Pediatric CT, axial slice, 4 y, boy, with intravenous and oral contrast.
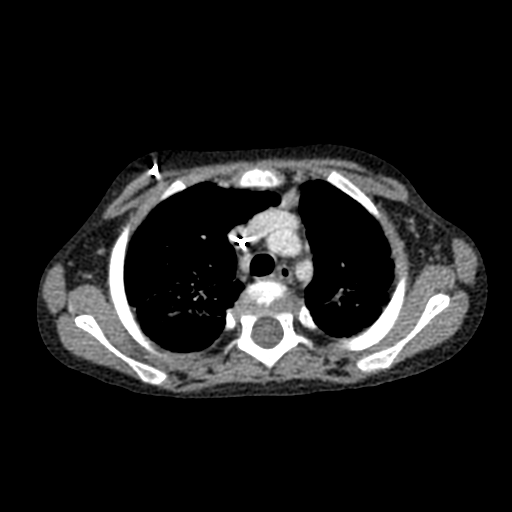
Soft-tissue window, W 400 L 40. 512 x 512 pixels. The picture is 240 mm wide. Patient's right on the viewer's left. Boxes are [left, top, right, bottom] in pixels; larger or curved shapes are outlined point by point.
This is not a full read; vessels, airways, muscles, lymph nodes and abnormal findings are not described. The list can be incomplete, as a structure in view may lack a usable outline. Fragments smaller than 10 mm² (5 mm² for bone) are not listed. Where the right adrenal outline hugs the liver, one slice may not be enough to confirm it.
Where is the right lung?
Outline 204,183 222,190 268,192 277,196 278,201 256,211 244,221 224,226 225,239 235,255 235,272 231,281 238,282 241,288 222,313 202,306 172,303 163,313 163,318 157,321 161,324 183,315 187,317 186,322 195,316 223,321 221,330 209,344 200,349 177,351 153,339 142,327 138,308 130,302 126,291 126,262 134,236 153,211 173,196 with a hole 192,269 201,280 196,283 196,288 204,287 208,281 218,283 218,287 210,291 216,295 224,293 218,302 193,303 187,299 191,289 189,283 195,280 with a hole 166,289 173,291 156,296 150,302 144,300 155,290.
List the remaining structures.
Spinal canal: [252, 316, 282, 348]
Esophagus: [276, 264, 294, 282]
Thymus: [280, 186, 299, 208]
Left lung: outline 318,180 355,201 376,222 393,264 391,280 385,290 387,296 379,305 377,316 348,335 333,335 325,331 314,320 306,302 306,289 314,278 315,261 300,213 300,198 303,186 with a hole 342,286 354,291 341,299 339,308 320,304
Skeleton: outline 81,315 90,315 101,330 105,339 121,354 135,362 143,364 161,372 165,375 165,377 158,383 149,380 144,380 127,361 110,350 96,337 76,324 75,319; outline 126,230 127,238 122,264 123,292 132,319 149,348 136,340 122,323 111,295 109,278 112,252 119,238; [163, 181, 184, 196]; [227, 312, 234, 327]; outline 281,314 291,315 291,327 294,333 297,336 305,339 307,342 299,341 284,352 271,365 267,365 238,346 237,341 241,337 243,329 241,318 244,315 249,315 255,317 249,336 251,340 256,345 264,349 271,349 275,347 284,336 282,325 277,318 277,316; [242, 170, 278, 186]; [248, 282, 284, 304]; [300, 307, 313, 326]; outline 332,172 335,172 340,175 357,188 371,202 377,213 371,211 356,198 330,181 328,177; outline 402,280 404,283 403,298 398,314 392,326 377,342 363,349 351,349 348,346 348,343 365,333 378,320 388,306 399,283; outline 438,294 447,296 449,298 448,304 441,311 433,316 401,347 389,365 386,367 375,367 364,370 358,366 358,363 364,358 391,348 403,340 418,323 429,299
Outer skin contour: outline 303,144 344,145 381,158 401,172 434,210 472,240 483,261 487,295 480,322 459,351 430,369 378,385 302,395 225,398 176,398 130,391 72,369 50,352 37,320 37,294 44,270 124,168 147,154 166,149 235,150